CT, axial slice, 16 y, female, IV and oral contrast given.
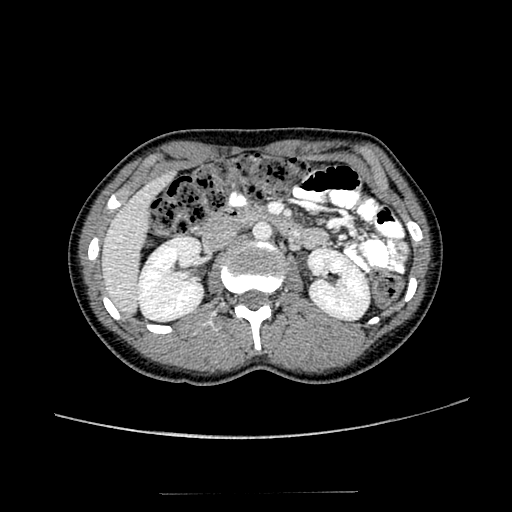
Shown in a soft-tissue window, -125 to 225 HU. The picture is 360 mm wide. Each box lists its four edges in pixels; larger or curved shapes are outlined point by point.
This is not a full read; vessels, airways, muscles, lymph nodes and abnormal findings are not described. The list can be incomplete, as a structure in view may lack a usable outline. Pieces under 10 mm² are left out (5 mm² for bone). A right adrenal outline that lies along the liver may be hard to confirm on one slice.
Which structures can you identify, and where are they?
Liver: outline (173, 170) (147, 203) (145, 232) (137, 251) (135, 309) (132, 313) (127, 313) (115, 305) (104, 282) (101, 257) (106, 236) (119, 211) (136, 192)
Right kidney: outline (181, 236) (195, 237) (201, 247) (199, 256) (179, 269) (182, 274) (200, 280) (203, 285) (201, 302) (189, 312) (170, 321) (148, 319) (141, 313) (137, 297) (143, 265) (157, 247)
Large intestine: outline (252, 151) (300, 157) (309, 168) (283, 198) (255, 201) (236, 187) (225, 196) (218, 209) (201, 220) (194, 231) (170, 238) (148, 234) (150, 201) (173, 178) (192, 173) (200, 164); left=371, top=271, right=405, bottom=308
Duodenum: outline (225, 206) (234, 207) (242, 210) (248, 208) (257, 208) (269, 215) (284, 217) (295, 223) (301, 229) (301, 232) (296, 237) (285, 236) (269, 219) (258, 218) (252, 220) (233, 220) (216, 218) (214, 216) (216, 212)
Small intestine: left=225, top=190, right=250, bottom=205; outline (335, 163) (345, 163) (355, 168) (367, 191) (379, 203) (387, 205) (400, 222) (410, 252) (408, 263) (400, 273) (378, 268) (366, 272) (345, 251) (354, 242) (383, 238) (368, 221) (345, 207) (292, 195) (294, 186) (313, 170); left=299, top=226, right=330, bottom=248
Spinal canal: left=242, top=289, right=265, bottom=309
Left kidney: outline (318, 247) (327, 247) (342, 253) (364, 272) (370, 290) (370, 302) (359, 319) (344, 321) (333, 317) (319, 308) (312, 300) (309, 289) (315, 276) (308, 265) (308, 257) (310, 252)
Skeleton: left=88, top=238, right=98, bottom=259; left=103, top=297, right=120, bottom=319; left=108, top=195, right=120, bottom=209; left=147, top=324, right=171, bottom=334; left=222, top=270, right=281, bottom=293; outline (239, 305) (243, 305) (252, 311) (256, 311) (264, 305) (269, 306) (269, 317) (262, 320) (260, 323) (260, 348) (258, 350) (254, 346) (249, 321) (243, 317) (240, 318) (235, 314) (234, 310); left=258, top=242, right=271, bottom=250; left=369, top=317, right=378, bottom=323; left=405, top=278, right=416, bottom=301; left=407, top=222, right=422, bottom=241
Outer skin contour: outline (196, 128) (352, 130) (377, 138) (394, 154) (428, 200) (439, 225) (443, 250) (439, 282) (431, 304) (415, 330) (396, 350) (372, 368) (333, 383) (302, 383) (259, 370) (215, 385) (191, 385) (144, 375) (125, 364) (101, 341) (86, 320) (70, 280) (68, 244) (78, 213) (99, 182) (132, 150) (159, 135)